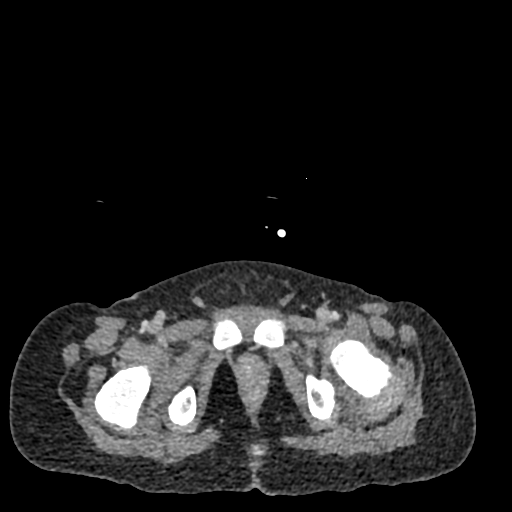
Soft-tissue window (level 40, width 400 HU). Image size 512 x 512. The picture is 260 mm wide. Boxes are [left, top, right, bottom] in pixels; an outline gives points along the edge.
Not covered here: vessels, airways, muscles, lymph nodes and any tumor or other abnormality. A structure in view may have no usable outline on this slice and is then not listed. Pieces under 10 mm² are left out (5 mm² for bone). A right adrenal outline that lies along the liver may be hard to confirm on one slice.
Pediatric CT, axial slice, 3 y, male, with contrast.
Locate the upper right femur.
Outline 139,365 147,367 150,374 150,386 137,411 136,422 128,428 114,425 106,421 98,413 95,406 96,395 101,387 115,374 126,368.
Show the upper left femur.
Outline 347,339 360,341 374,357 382,360 389,368 390,377 388,382 373,397 365,397 353,389 336,372 330,362 329,356 332,350 339,343.
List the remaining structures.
Remaining bones: outline 188,386 193,390 195,395 195,414 193,418 185,425 180,425 172,421 168,412 168,408 174,397; outline 225,320 230,320 236,325 241,334 241,339 237,343 222,349 218,349 213,342 214,335 218,323; outline 264,320 275,320 281,323 283,343 280,346 270,347 258,343 254,340 255,330; outline 308,376 312,376 317,380 325,380 330,383 333,388 334,405 328,418 320,419 315,417 310,411 308,406 306,389 306,378
Body surface (skin): outline 233,260 283,264 352,284 384,298 415,304 430,314 454,346 473,397 475,434 464,460 447,473 422,481 370,485 347,491 273,495 255,491 149,492 104,479 47,470 21,453 10,429 11,380 27,338 44,317 72,303 115,302 177,274